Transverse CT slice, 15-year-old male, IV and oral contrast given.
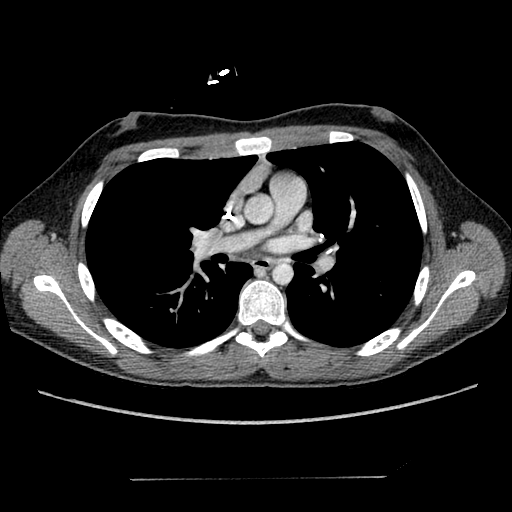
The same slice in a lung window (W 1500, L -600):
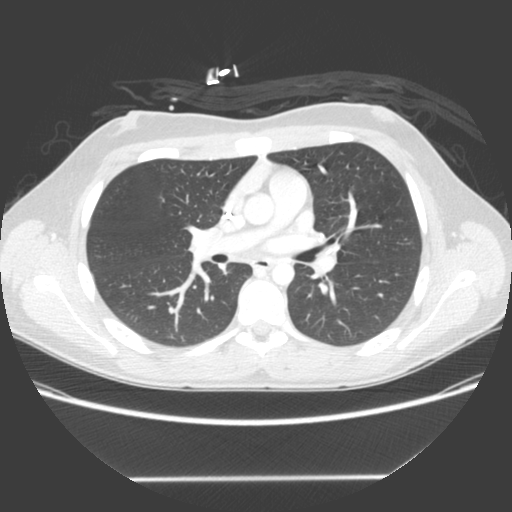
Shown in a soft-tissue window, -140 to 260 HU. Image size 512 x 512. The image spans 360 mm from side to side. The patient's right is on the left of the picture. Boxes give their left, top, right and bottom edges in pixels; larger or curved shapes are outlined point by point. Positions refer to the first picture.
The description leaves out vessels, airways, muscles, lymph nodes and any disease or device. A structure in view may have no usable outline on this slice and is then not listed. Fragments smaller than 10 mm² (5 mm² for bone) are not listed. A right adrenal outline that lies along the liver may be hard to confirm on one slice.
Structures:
The spinal canal is at outline (258, 319) (265, 320) (271, 325) (271, 329) (267, 334) (257, 335) (251, 331) (250, 326). The right lung is at outline (243, 156) (254, 156) (255, 162) (227, 196) (219, 220) (207, 229) (193, 225) (187, 228) (191, 235) (188, 249) (193, 255) (189, 275) (179, 286) (156, 293) (158, 296) (178, 295) (177, 304) (168, 309) (175, 315) (177, 323) (184, 294) (195, 276) (200, 276) (206, 286) (210, 281) (201, 264) (216, 254) (223, 254) (227, 260) (217, 266) (225, 274) (229, 262) (242, 262) (251, 267) (250, 276) (239, 289) (231, 321) (220, 333) (193, 345) (175, 347) (147, 339) (111, 311) (100, 296) (88, 266) (86, 234) (103, 190) (120, 172) (141, 162) (158, 158) (219, 160); 109.3 cm². Left lung at outline (339, 142) (365, 144) (396, 168) (409, 191) (421, 234) (419, 269) (404, 307) (376, 335) (360, 343) (341, 346) (305, 335) (294, 326) (288, 312) (286, 290) (294, 278) (295, 256) (322, 246) (327, 238) (314, 228) (313, 199) (308, 182) (295, 169) (280, 162) (283, 150) with a hole (350, 195) (356, 203) (357, 213) (354, 228) (346, 234) (347, 198) with a hole (336, 240) (340, 245) (336, 263) (326, 274) (334, 286) (336, 299) (332, 301) (328, 293) (323, 294) (319, 289) (318, 284) (326, 282) (325, 278) (312, 278) (313, 270) (307, 264) (327, 244); 98.3 cm². Heart: outline (259, 162) (275, 164) (300, 175) (308, 186) (311, 198) (313, 224) (309, 234) (293, 247) (272, 255) (259, 255) (241, 249) (222, 225) (226, 201) (247, 172); 32.4 cm². Esophagus at left=252, top=258, right=274, bottom=268. The bones are at outline (38, 275) (51, 276) (57, 282) (72, 311) (86, 327) (95, 334) (108, 341) (115, 348) (115, 353) (111, 353) (99, 340) (96, 339) (77, 322) (66, 304) (58, 295) (50, 291) (40, 291) (35, 286) (33, 279); outline (79, 264) (84, 265) (91, 276) (94, 288) (92, 299) (90, 299) (84, 293) (81, 286) (78, 275); outline (100, 182) (101, 191) (86, 224) (83, 225) (81, 219) (83, 205) (88, 194); outline (107, 319) (114, 320) (132, 331) (138, 336) (140, 341) (149, 352) (143, 353) (135, 350) (123, 344) (114, 337) (106, 327) (104, 321); outline (158, 148) (176, 149) (178, 154) (177, 156) (160, 156) (142, 161) (138, 159) (144, 152); outline (234, 330) (234, 334) (216, 345) (212, 349) (204, 352) (191, 353) (203, 344); outline (252, 137) (268, 138) (271, 142) (269, 149) (263, 153) (240, 154) (236, 148) (235, 143) (240, 139); outline (277, 331) (282, 331) (287, 339) (281, 345) (270, 348) (263, 356) (261, 356) (254, 349) (241, 344) (236, 340) (236, 337) (241, 332) (245, 332) (251, 336) (253, 341) (257, 343) (265, 343) (269, 340) (270, 336); outline (258, 280) (270, 283) (280, 293) (284, 306) (284, 320) (280, 324) (271, 324) (261, 318) (248, 325) (245, 325) (240, 321) (238, 315) (240, 312) (241, 294) (251, 283); outline (286, 322) (291, 329) (302, 338) (301, 339) (297, 338) (285, 329) (284, 324); left=330, top=132, right=352, bottom=142; outline (391, 329) (398, 330) (398, 334) (397, 337) (387, 347) (371, 355) (360, 355) (358, 353) (370, 340); outline (466, 270) (472, 271) (475, 274) (475, 278) (468, 285) (457, 288) (450, 293) (438, 307) (437, 311) (428, 324) (405, 346) (399, 348) (397, 346) (398, 344) (413, 330) (418, 328) (425, 322) (436, 309) (442, 296) (457, 275); outline (407, 175) (409, 175) (416, 185) (423, 204) (426, 220) (425, 231) (423, 230) (418, 218) (412, 194) (406, 178); outline (425, 267) (428, 270) (428, 281) (425, 292) (421, 300) (417, 304) (414, 291) (420, 272). Skin surface: outline (332, 103) (378, 106) (399, 116) (428, 142) (461, 182) (510, 226) (510, 295) (502, 315) (489, 328) (450, 352) (392, 379) (371, 385) (328, 389) (169, 389) (137, 385) (65, 361) (27, 341) (12, 328) (1, 296) (1, 220) (102, 126) (134, 112) (256, 120) (307, 106).